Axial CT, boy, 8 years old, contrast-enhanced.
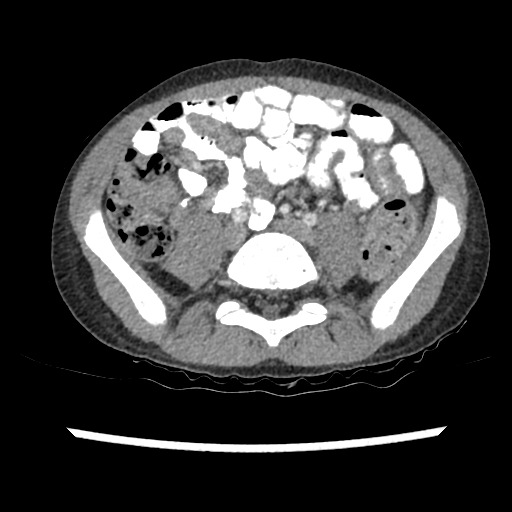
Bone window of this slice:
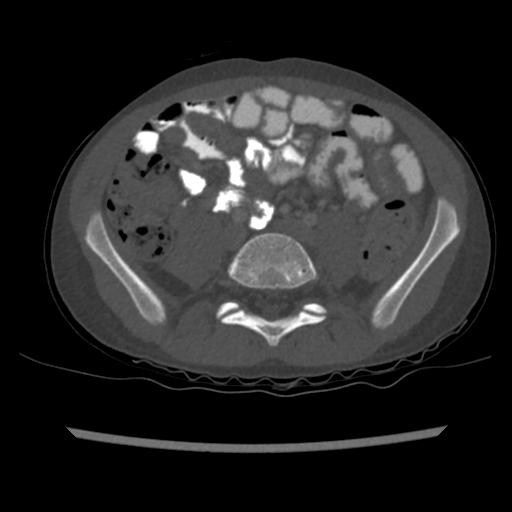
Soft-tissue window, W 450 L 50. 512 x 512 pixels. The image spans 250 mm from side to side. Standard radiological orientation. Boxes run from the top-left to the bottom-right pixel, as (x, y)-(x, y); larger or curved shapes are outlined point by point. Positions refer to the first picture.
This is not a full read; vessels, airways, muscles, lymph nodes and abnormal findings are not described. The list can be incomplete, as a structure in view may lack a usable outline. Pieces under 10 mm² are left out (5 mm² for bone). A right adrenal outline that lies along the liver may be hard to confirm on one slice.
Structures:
- Small intestine: outline (262, 84) (273, 84) (295, 93) (352, 100) (383, 113) (396, 135) (410, 142) (419, 155) (424, 170) (423, 213) (419, 213) (408, 197) (394, 193) (382, 198) (368, 211) (349, 214) (344, 211) (344, 197) (328, 195) (315, 198) (308, 181) (299, 177) (275, 192) (274, 215) (267, 227) (260, 231) (249, 229) (249, 210) (245, 206) (235, 207) (229, 215) (201, 210) (179, 224) (171, 221) (172, 212) (184, 197) (174, 177) (178, 168) (183, 166) (197, 172) (206, 177) (211, 186) (221, 187) (227, 182) (226, 165) (221, 159) (183, 161) (160, 150) (147, 155) (130, 141) (131, 136) (148, 118) (173, 102) (240, 92)
- Large intestine: outline (129, 145) (145, 156) (161, 152) (174, 164) (172, 179) (181, 192) (168, 217) (177, 230) (177, 243) (166, 256) (153, 262) (136, 258) (120, 243) (104, 212) (110, 177); outline (392, 196) (401, 196) (409, 201) (418, 216) (419, 228) (391, 272) (380, 281) (369, 281) (362, 277) (358, 270) (358, 248) (373, 212) (384, 199)
- Bones: outline (96, 211) (100, 212) (107, 234) (117, 252) (161, 300) (165, 311) (165, 319) (162, 323) (155, 325) (141, 316) (122, 283) (85, 242) (86, 226) (90, 216); outline (226, 301) (234, 301) (246, 312) (270, 321) (295, 315) (305, 303) (310, 302) (320, 304) (327, 311) (325, 319) (319, 323) (303, 325) (296, 328) (284, 335) (277, 345) (271, 346) (263, 336) (251, 329) (236, 324) (223, 324) (216, 317) (216, 312) (220, 305); outline (267, 232) (285, 234) (297, 241) (310, 258) (317, 277) (297, 287) (274, 289) (248, 287) (232, 279) (227, 271) (239, 249) (254, 236); outline (439, 197) (445, 198) (455, 207) (460, 232) (416, 282) (393, 322) (383, 329) (375, 327) (371, 321) (374, 307) (423, 247) (434, 222)
- Skin surface: outline (289, 58) (331, 64) (373, 80) (422, 112) (457, 147) (479, 188) (489, 232) (485, 281) (467, 317) (446, 337) (414, 356) (358, 371) (296, 381) (203, 377) (152, 365) (98, 340) (67, 308) (57, 289) (51, 266) (56, 204) (66, 176) (81, 151) (122, 109) (184, 70) (228, 59)